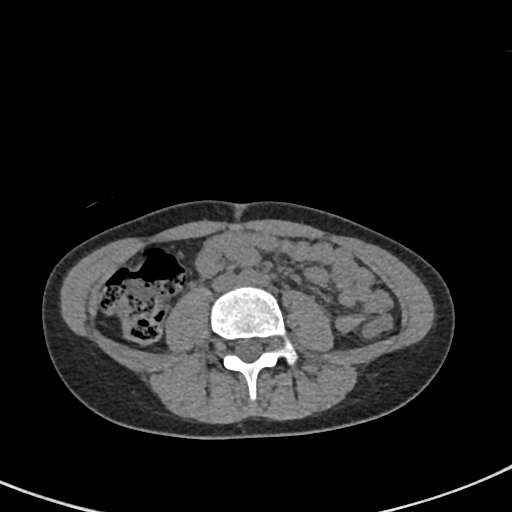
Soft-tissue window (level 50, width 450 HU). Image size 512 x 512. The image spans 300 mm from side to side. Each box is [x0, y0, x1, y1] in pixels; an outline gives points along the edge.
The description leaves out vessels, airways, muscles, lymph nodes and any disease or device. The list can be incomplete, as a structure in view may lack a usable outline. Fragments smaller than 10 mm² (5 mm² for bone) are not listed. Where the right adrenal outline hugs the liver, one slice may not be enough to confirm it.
Transverse CT slice, female, 14 years old.
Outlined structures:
Large bowel: outline 151,245 165,246 179,257 187,270 187,282 171,299 163,320 161,338 143,344 123,336 117,315 101,313 98,293 102,283 116,268; [360, 312, 393, 340]. Small bowel: outline 232,231 268,234 293,242 304,240 310,246 327,242 334,248 346,248 358,266 369,269 375,276 371,290 387,292 393,305 343,335 334,327 334,319 358,312 363,306 359,302 351,306 340,303 331,279 324,287 307,278 303,269 319,266 318,262 298,261 288,255 262,249 258,250 262,258 255,265 243,267 231,261 210,279 202,278 196,269 195,258 203,244 216,234. Bone: outline 239,288 255,288 273,297 282,317 283,334 227,338 212,329 211,317 215,303 225,294; outline 287,341 291,345 292,350 294,352 294,360 292,362 289,362 284,355 279,355 274,365 262,367 258,371 256,376 256,393 255,398 252,399 250,397 248,383 245,376 238,370 228,369 224,365 224,358 228,355 233,355 244,363 253,363 264,353 277,352 280,348 285,346. Body surface (skin): outline 198,200 278,201 308,206 361,224 419,255 444,281 454,310 449,349 430,382 401,407 370,421 329,431 278,437 193,439 159,435 118,425 88,408 63,382 46,346 42,301 52,270 69,251 96,234 155,210.